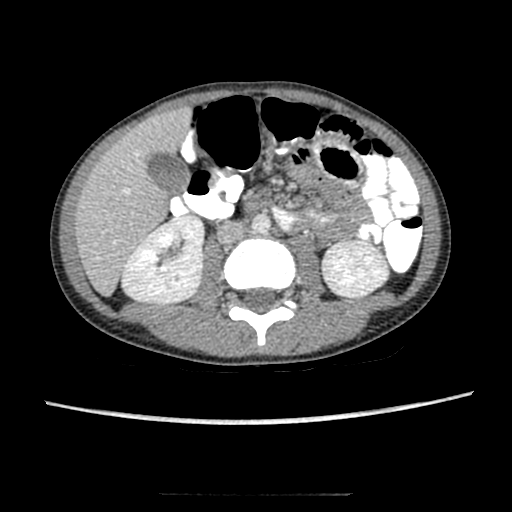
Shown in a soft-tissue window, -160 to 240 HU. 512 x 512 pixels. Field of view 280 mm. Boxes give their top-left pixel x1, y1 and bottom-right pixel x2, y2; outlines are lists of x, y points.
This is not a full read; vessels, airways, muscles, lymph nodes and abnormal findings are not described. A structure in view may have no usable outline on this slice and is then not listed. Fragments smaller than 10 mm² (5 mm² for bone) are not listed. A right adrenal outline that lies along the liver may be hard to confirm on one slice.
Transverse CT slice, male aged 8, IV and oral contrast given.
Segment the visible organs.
[{"structure": "liver", "location": ["outline [183, 107, 191, 107, 192, 111, 179, 149, 175, 153, 160, 151, 152, 154, 146, 167, 151, 180, 167, 197, 167, 215, 129, 251, 112, 293, 101, 295, 86, 273, 76, 236, 82, 190, 100, 158, 132, 127, 157, 114]"]},
{"structure": "right kidney", "location": ["outline [184, 214, 198, 216, 204, 226, 202, 269, 196, 291, 187, 299, 174, 303, 145, 302, 130, 297, 124, 291, 121, 279, 128, 258, 156, 228]"]},
{"structure": "gallbladder", "location": ["x1=149 y1=153 x2=189 y2=194"]},
{"structure": "large intestine", "location": ["outline [232, 95, 276, 96, 313, 104, 325, 109, 326, 113, 312, 137, 287, 149, 258, 175, 230, 216, 211, 220, 193, 211, 174, 215, 171, 199, 183, 194, 192, 181, 181, 146, 194, 108]", "x1=384 y1=216 x2=422 y2=273"]},
{"structure": "small intestine", "location": ["outline [332, 114, 350, 116, 371, 130, 402, 161, 415, 185, 420, 202, 419, 213, 388, 223, 378, 244, 364, 239, 316, 240, 302, 234, 287, 234, 265, 211, 250, 211, 244, 206, 245, 196, 257, 186, 267, 187, 272, 198, 282, 206, 293, 208, 301, 203, 303, 193, 283, 172, 283, 160, 292, 149, 309, 143, 324, 119]"]},
{"structure": "left kidney", "location": ["outline [349, 240, 360, 240, 372, 244, 383, 253, 387, 261, 389, 269, 387, 279, 376, 289, 364, 295, 336, 295, 329, 290, 323, 277, 322, 258, 325, 253, 334, 244]"]},
{"structure": "bones", "location": ["outline [257, 238, 276, 241, 290, 253, 295, 271, 291, 283, 286, 287, 273, 288, 261, 285, 236, 288, 225, 278, 224, 266, 231, 253, 244, 240]", "outline [234, 306, 247, 309, 258, 315, 266, 314, 273, 309, 279, 307, 285, 307, 290, 309, 293, 312, 293, 315, 288, 320, 278, 320, 272, 323, 265, 331, 265, 343, 259, 345, 257, 343, 257, 332, 251, 325, 245, 320, 233, 320, 230, 317, 229, 311]"]},
{"structure": "skin surface", "location": ["outline [269, 81, 306, 84, 337, 94, 386, 121, 419, 152, 442, 192, 451, 234, 447, 267, 433, 296, 406, 322, 369, 343, 334, 357, 283, 365, 221, 366, 186, 361, 125, 343, 94, 327, 64, 295, 54, 272, 50, 251, 54, 205, 73, 165, 107, 129, 159, 98, 202, 84]"]}]